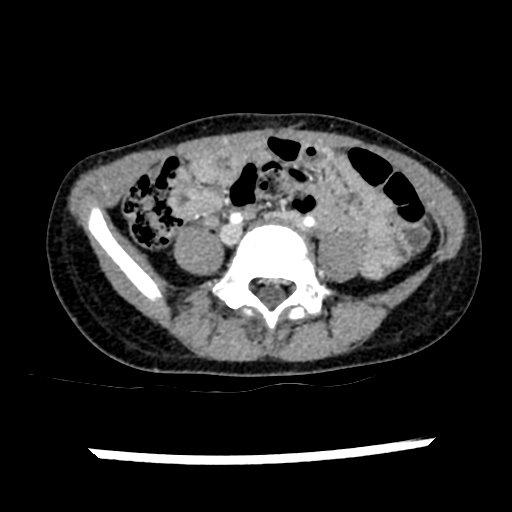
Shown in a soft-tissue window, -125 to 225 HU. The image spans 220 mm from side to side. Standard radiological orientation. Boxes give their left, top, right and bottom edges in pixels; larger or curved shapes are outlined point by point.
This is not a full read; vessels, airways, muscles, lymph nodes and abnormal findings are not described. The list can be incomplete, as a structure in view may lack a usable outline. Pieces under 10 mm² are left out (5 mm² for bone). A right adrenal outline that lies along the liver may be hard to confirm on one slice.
Axial CT image, 3-year-old female, with intravenous contrast.
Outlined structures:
Small bowel: outline (270, 134) (316, 142) (335, 149) (360, 146) (386, 158) (406, 175) (425, 206) (430, 231) (427, 243) (384, 276) (378, 279) (363, 277) (355, 240) (344, 231) (319, 232) (317, 229) (313, 213) (318, 207) (318, 200) (306, 188) (317, 179) (316, 176) (304, 167) (276, 158) (263, 161) (248, 159) (241, 165) (221, 191) (223, 205) (216, 226) (209, 227) (200, 216) (189, 219) (176, 209) (173, 197) (177, 192) (201, 185) (187, 157) (190, 152); left=244, top=207, right=256, bottom=220
Large bowel: outline (172, 154) (180, 154) (186, 159) (191, 175) (190, 182) (177, 190) (171, 199) (173, 208) (185, 220) (185, 225) (166, 245) (153, 249) (141, 245) (132, 237) (128, 222) (122, 213) (122, 200) (129, 187) (144, 172); outline (248, 161) (253, 161) (256, 164) (277, 161) (303, 170) (308, 176) (303, 189) (315, 197) (317, 202) (315, 208) (307, 213) (299, 213) (283, 197) (262, 200) (248, 206) (232, 206) (228, 200) (228, 190) (243, 165)
Bone: outline (95, 208) (100, 211) (112, 237) (156, 285) (160, 294) (159, 296) (152, 299) (145, 295) (93, 235) (89, 228) (89, 221) (92, 210); outline (264, 225) (290, 229) (301, 238) (306, 249) (305, 257) (313, 267) (314, 276) (328, 292) (322, 296) (318, 311) (310, 313) (304, 308) (302, 317) (290, 317) (291, 311) (302, 308) (302, 305) (286, 306) (278, 314) (273, 327) (268, 325) (256, 307) (244, 304) (232, 308) (213, 289) (230, 269) (245, 235) with a hole (258, 276) (291, 280) (296, 284) (296, 289) (271, 312) (248, 289) (248, 282)
Body surface (skin): outline (242, 112) (317, 113) (348, 119) (405, 144) (441, 166) (458, 181) (469, 196) (477, 216) (481, 261) (470, 303) (446, 334) (416, 353) (384, 363) (301, 376) (245, 378) (143, 371) (108, 356) (81, 333) (55, 292) (47, 259) (50, 212) (66, 175) (80, 161) (98, 152) (199, 118)